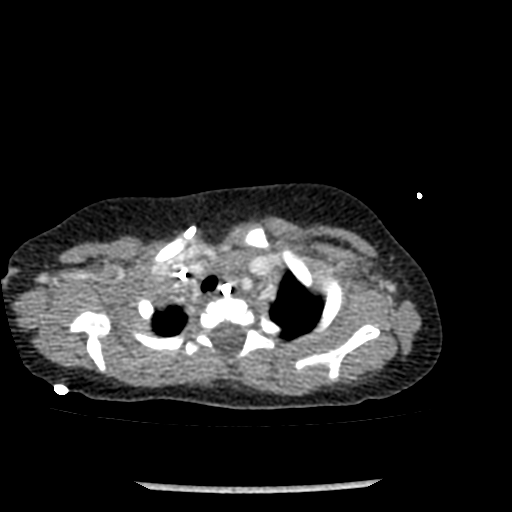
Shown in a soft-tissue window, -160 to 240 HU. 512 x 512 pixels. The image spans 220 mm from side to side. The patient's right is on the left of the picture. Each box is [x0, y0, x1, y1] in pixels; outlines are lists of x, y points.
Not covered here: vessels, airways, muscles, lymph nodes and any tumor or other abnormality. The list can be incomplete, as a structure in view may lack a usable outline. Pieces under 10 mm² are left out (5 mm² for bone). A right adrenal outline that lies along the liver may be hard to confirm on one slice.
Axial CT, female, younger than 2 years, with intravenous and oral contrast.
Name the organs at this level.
Spinal canal, right lung, left lung and esophagus.
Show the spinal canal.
Outline 225,321 240,325 246,333 245,342 242,347 236,353 233,354 220,353 213,345 209,336 209,332 214,326.
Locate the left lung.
Outline 288,272 312,295 318,297 322,304 320,315 313,327 292,338 283,336 282,328 270,315 270,310 282,286 282,280.
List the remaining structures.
- Right lung: outline 172,308 176,308 184,316 182,326 177,332 171,335 164,335 157,332 154,328 155,314 157,312 165,313
- Esophagus: [216, 276, 240, 297]
- Bones: outline 86,311 95,314 103,314 108,319 109,322 108,332 104,335 99,335 97,337 100,344 102,359 104,362 104,369 102,370 99,368 87,350 87,341 89,338 89,334 85,331 71,331 70,325 77,317; [135, 333, 182, 349]; [138, 300, 152, 319]; [155, 239, 183, 262]; [186, 343, 196, 354]; [197, 335, 211, 346]; outline 219,299 242,300 247,306 246,309 251,312 253,316 253,321 245,325 242,325 240,323 224,319 213,327 204,327 200,320 201,315 206,312 206,308 209,303 215,302; [240, 330, 273, 355]; [245, 228, 267, 247]; [261, 317, 278, 333]; [283, 251, 311, 285]; outline 365,325 371,325 377,328 379,331 378,335 347,352 342,357 339,363 338,374 336,377 331,378 329,376 330,367 326,362 307,364 299,369 296,367 296,363 299,360 314,355 325,354 339,348 360,328; outline 332,281 336,282 340,288 341,302 339,309 334,317 324,328 322,328 323,312 326,305 328,293 325,288 327,286 327,283
- Skin surface: outline 284,182 326,184 356,197 380,219 423,271 439,311 441,346 431,368 415,383 393,395 347,406 237,410 168,400 117,402 93,399 60,391 27,366 1,303 1,275 15,252 28,240 78,210 109,198 179,195